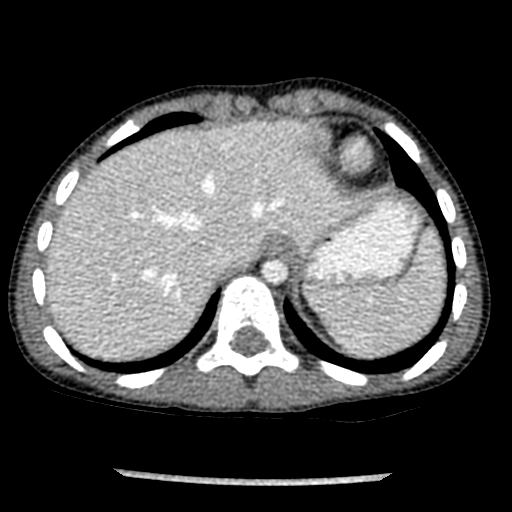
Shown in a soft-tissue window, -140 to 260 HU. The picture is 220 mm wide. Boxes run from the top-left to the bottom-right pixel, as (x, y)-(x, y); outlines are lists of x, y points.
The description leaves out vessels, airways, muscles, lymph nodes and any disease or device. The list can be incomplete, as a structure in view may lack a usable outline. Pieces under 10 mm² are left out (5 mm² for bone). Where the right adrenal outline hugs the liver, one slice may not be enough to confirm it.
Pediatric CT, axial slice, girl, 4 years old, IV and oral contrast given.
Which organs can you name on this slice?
Spinal canal, right lung, left lung, heart, esophagus, liver, spleen and stomach.
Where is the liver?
Outline (283, 116) (293, 116) (311, 125) (321, 164) (340, 189) (357, 192) (385, 183) (390, 183) (391, 187) (356, 213) (324, 229) (304, 256) (300, 255) (290, 235) (266, 236) (246, 269) (219, 282) (187, 333) (159, 354) (132, 361) (110, 361) (92, 357) (71, 346) (58, 331) (50, 313) (47, 262) (60, 214) (83, 178) (109, 156) (164, 130) (208, 130) (235, 122).
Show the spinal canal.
At (234, 328)-(264, 353).
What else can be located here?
Right lung: outline (214, 296) (217, 297) (215, 310) (207, 329) (194, 345) (172, 362) (160, 367) (131, 372) (115, 371) (103, 366) (105, 364) (143, 362) (172, 350) (190, 334) (200, 320) (208, 303); outline (177, 112) (186, 112) (193, 114) (197, 117) (197, 119) (195, 121) (166, 127) (133, 141) (126, 141) (131, 136) (139, 132) (151, 121) (161, 116)
Left lung: outline (287, 304) (320, 342) (343, 358) (364, 363) (385, 360) (413, 348) (430, 335) (444, 317) (444, 319) (436, 338) (417, 360) (405, 367) (395, 370) (371, 371) (340, 365) (323, 359) (313, 353) (300, 340) (291, 327) (284, 310); outline (380, 134) (383, 134) (394, 141) (419, 170) (431, 190) (445, 222) (447, 232) (446, 238) (441, 233) (435, 220) (421, 201) (411, 191) (397, 183) (392, 171) (390, 155) (380, 138)
Heart: (333, 134)-(372, 172)
Esophagus: (264, 235)-(293, 257)
Spleen: outline (429, 226) (435, 229) (440, 241) (445, 276) (441, 307) (432, 326) (410, 345) (381, 356) (358, 355) (343, 348) (311, 306) (304, 292) (304, 283) (334, 288) (366, 288) (397, 282) (412, 266)
Stomach: outline (388, 196) (410, 205) (420, 218) (419, 232) (405, 270) (392, 277) (359, 283) (306, 282) (302, 275) (304, 263) (318, 244) (377, 199)
Bones: (32, 269)-(45, 304); (37, 222)-(52, 250); outline (49, 326) (61, 338) (69, 354) (82, 367) (81, 370) (76, 369) (50, 347) (44, 337) (44, 330); (55, 170)-(78, 204); (107, 120)-(138, 144); (118, 370)-(161, 388); outline (244, 276) (255, 278) (269, 290) (278, 316) (279, 338) (284, 349) (296, 357) (295, 369) (287, 371) (276, 365) (264, 365) (252, 374) (240, 372) (230, 364) (221, 364) (207, 371) (199, 369) (198, 361) (217, 342) (217, 320) (224, 292) (235, 279) with a hole (251, 323) (273, 344) (275, 353) (269, 354) (266, 351) (247, 358) (229, 348) (227, 342) (233, 338) (234, 331); outline (324, 362) (360, 374) (365, 378) (365, 381) (361, 385) (353, 385) (334, 379) (326, 372) (323, 366); (385, 122)-(419, 161); outline (439, 342) (445, 342) (446, 345) (443, 353) (437, 360) (420, 374) (405, 379) (404, 374) (410, 370) (433, 346); (437, 189)-(455, 221); (452, 237)-(466, 267); (453, 284)-(466, 319)
Skin surface: outline (301, 77) (346, 82) (391, 104) (421, 132) (455, 180) (477, 228) (490, 290) (485, 335) (467, 366) (449, 381) (418, 393) (294, 413) (201, 414) (134, 406) (72, 391) (37, 372) (22, 354) (12, 330) (7, 302) (8, 284) (14, 252) (26, 217) (41, 189) (64, 159) (108, 120) (154, 96) (195, 85) (256, 84)